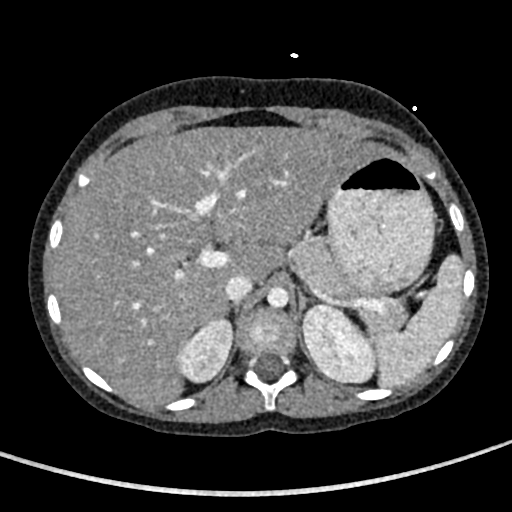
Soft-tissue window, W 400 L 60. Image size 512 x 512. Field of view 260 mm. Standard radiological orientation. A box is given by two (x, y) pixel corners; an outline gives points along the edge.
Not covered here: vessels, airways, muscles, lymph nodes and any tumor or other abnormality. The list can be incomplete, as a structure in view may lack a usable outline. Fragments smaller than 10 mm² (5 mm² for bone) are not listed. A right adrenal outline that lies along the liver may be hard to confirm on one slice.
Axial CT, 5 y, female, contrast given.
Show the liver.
Outline (204, 127) (303, 128) (334, 132) (388, 146) (403, 154) (409, 163) (380, 154) (352, 168) (331, 191) (311, 224) (288, 244) (282, 263) (230, 309) (204, 323) (184, 341) (174, 357) (175, 368) (183, 381) (180, 394) (164, 405) (140, 404) (109, 383) (84, 357) (70, 334) (57, 287) (62, 234) (85, 187) (113, 158) (143, 140).
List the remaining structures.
Right kidney: outline (219, 319) (226, 319) (231, 324) (232, 337) (227, 356) (213, 378) (206, 382) (192, 381) (178, 369) (176, 364) (178, 353) (185, 343) (203, 326)
Vertebral canal: outline (263, 351) (275, 352) (282, 361) (281, 372) (277, 377) (273, 379) (267, 379) (261, 376) (256, 370) (256, 359)
Pancreas: outline (318, 236) (324, 238) (326, 246) (338, 269) (359, 293) (357, 298) (342, 300) (332, 297) (316, 288) (293, 269) (290, 253) (294, 245) (300, 240) (308, 240); outline (384, 299) (390, 299) (399, 302) (404, 307) (407, 316) (400, 329) (396, 331) (377, 330) (373, 333) (371, 338) (368, 332) (368, 327) (358, 314) (358, 311) (366, 310) (378, 313) (387, 313) (390, 311) (390, 308) (384, 301)
Left adrenal: outline (296, 287) (301, 290) (305, 297) (311, 297) (314, 300) (307, 301) (305, 303) (305, 308) (301, 311) (301, 320) (299, 319) (299, 297)
Left kidney: outline (315, 304) (326, 304) (337, 309) (367, 337) (375, 358) (375, 370) (367, 381) (360, 383) (339, 381) (327, 375) (316, 364) (303, 332) (304, 315)
Stomach: outline (379, 156) (399, 161) (421, 181) (434, 208) (434, 238) (427, 266) (415, 282) (399, 290) (363, 292) (345, 275) (332, 254) (327, 238) (326, 213) (339, 184) (357, 167)
Spleen: outline (450, 255) (458, 256) (462, 263) (461, 301) (455, 325) (433, 358) (415, 377) (396, 387) (381, 387) (375, 334) (401, 333) (406, 329) (436, 287) (438, 271)
Bone: (48, 295)-(60, 322); (50, 221)-(62, 247); (79, 175)-(89, 185); (84, 367)-(111, 391); (167, 399)-(194, 410); outline (249, 371) (252, 371) (262, 383) (269, 386) (278, 382) (289, 371) (292, 371) (294, 373) (295, 380) (278, 391) (273, 398) (273, 408) (268, 409) (266, 407) (266, 399) (262, 392) (258, 388) (246, 381) (246, 375); (358, 389)-(390, 399); (434, 341)-(452, 363); (450, 205)-(463, 230); (463, 270)-(473, 295)
Body surface (skin): outline (205, 76) (316, 77) (365, 84) (404, 105) (439, 143) (477, 210) (487, 250) (488, 289) (483, 319) (467, 357) (451, 380) (428, 401) (395, 417) (335, 433) (290, 435) (268, 432) (238, 439) (203, 439) (163, 435) (111, 417) (83, 399) (61, 374) (39, 333) (28, 289) (30, 242) (40, 206) (77, 144) (107, 112) (157, 86)